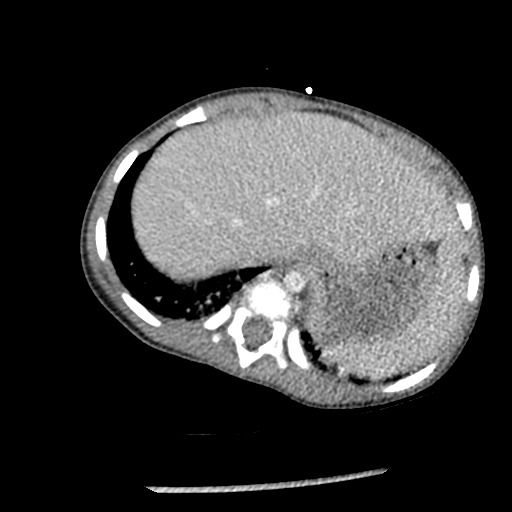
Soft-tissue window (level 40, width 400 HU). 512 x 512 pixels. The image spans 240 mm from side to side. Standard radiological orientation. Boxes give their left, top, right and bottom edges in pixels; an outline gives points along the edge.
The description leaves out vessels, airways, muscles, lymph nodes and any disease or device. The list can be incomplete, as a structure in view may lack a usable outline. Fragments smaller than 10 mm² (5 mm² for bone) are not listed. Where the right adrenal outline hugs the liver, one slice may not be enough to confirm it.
Axial CT, girl, 2 years old, with intravenous and oral contrast.
Structures:
[{"structure": "spinal canal", "location": ["left=242, top=314, right=272, bottom=347"]},
{"structure": "right lung", "location": ["outline (145, 151) (150, 151) (151, 156) (134, 191) (132, 213) (135, 233) (146, 256) (162, 270) (179, 278) (199, 278) (231, 268) (259, 269) (232, 300) (197, 321) (166, 320) (150, 312) (121, 286) (108, 259) (106, 215) (112, 195) (137, 156)"], "area": "about 18.0 cm² on this slice"},
{"structure": "liver", "location": ["outline (300, 111) (320, 113) (353, 124) (427, 173) (440, 186) (451, 208) (452, 218) (446, 232) (434, 240) (411, 239) (386, 245) (350, 265) (340, 264) (331, 254) (313, 245) (187, 278) (172, 277) (153, 265) (136, 237) (131, 204) (142, 171) (158, 149) (170, 138) (197, 126) (234, 118)"], "area": "about 85.3 cm² on this slice"},
{"structure": "spleen", "location": ["outline (455, 232) (463, 239) (464, 292) (449, 332) (432, 354) (400, 372) (372, 377) (339, 369) (322, 356) (322, 347) (327, 344) (388, 340) (402, 333) (430, 301) (437, 280) (438, 246) (445, 236)"], "area": "about 14.9 cm² on this slice"},
{"structure": "skeleton", "location": ["left=95, top=218, right=106, bottom=259", "left=114, top=151, right=137, bottom=181", "outline (124, 294) (127, 294) (140, 304) (159, 322) (159, 324) (156, 326) (152, 325) (142, 319) (125, 302) (123, 298)", "left=177, top=107, right=205, bottom=125", "left=205, top=305, right=230, bottom=329", "left=212, top=334, right=221, bottom=344", "outline (242, 307) (250, 312) (250, 315) (245, 317) (241, 326) (241, 332) (244, 339) (241, 346) (249, 352) (256, 353) (259, 350) (260, 346) (271, 339) (274, 329) (272, 324) (275, 321) (283, 322) (285, 324) (285, 332) (281, 339) (282, 349) (279, 354) (279, 358) (286, 363) (285, 367) (280, 367) (277, 357) (270, 353) (263, 353) (245, 367) (242, 367) (240, 365) (240, 358) (236, 346) (236, 340) (229, 333) (228, 328) (234, 319) (235, 312)", "left=248, top=281, right=289, bottom=319", "left=288, top=329, right=306, bottom=367", "outline (431, 364) (434, 365) (433, 369) (427, 376) (417, 383) (402, 390) (391, 392) (385, 390) (386, 388) (398, 381) (418, 372)", "left=456, top=203, right=471, bottom=229", "left=465, top=267, right=478, bottom=299"]},
{"structure": "outer skin contour", "location": ["outline (245, 86) (310, 92) (382, 116) (434, 146) (465, 181) (475, 202) (482, 231) (485, 256) (483, 294) (477, 318) (459, 355) (445, 374) (423, 391) (400, 401) (373, 407) (321, 409) (304, 405) (261, 385) (148, 345) (123, 326) (91, 289) (81, 260) (82, 223) (90, 198) (112, 160) (140, 132) (179, 106) (206, 94)"]}]